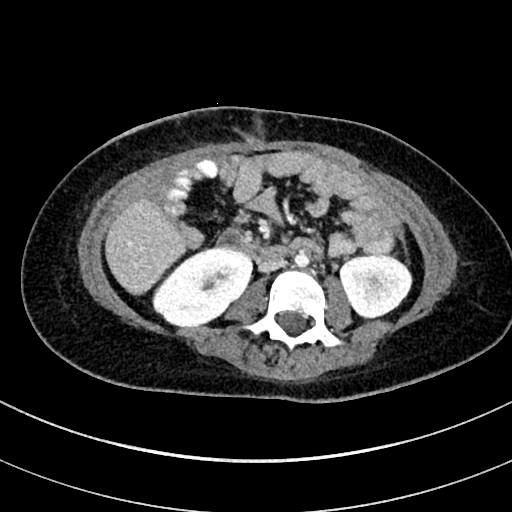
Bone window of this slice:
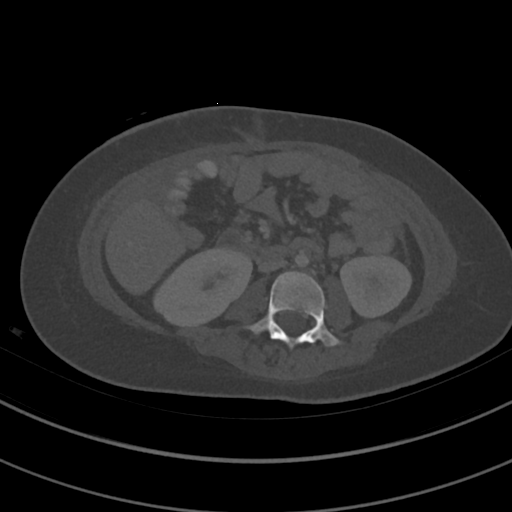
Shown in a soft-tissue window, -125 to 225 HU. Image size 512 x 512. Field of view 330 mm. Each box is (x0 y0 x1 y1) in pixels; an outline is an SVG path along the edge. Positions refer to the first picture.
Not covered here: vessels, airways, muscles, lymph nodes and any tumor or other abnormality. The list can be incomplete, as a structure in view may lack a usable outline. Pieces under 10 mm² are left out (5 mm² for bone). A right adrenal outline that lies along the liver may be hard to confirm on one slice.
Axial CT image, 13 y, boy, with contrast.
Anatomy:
Liver: outline M141 198L150 200L160 209L180 233L185 249L146 291L134 294L113 274L106 256V238L117 216Z. Duodenum: outline M228 228H237L249 241L261 247H268L273 245L285 246L297 237H306L319 245L321 252L315 251L303 245L281 258L269 261H259L252 258L246 252L240 249L216 246L217 239L222 232Z. The small intestine is at outline M285 151L313 154L358 177L392 231V249L388 253L370 254L358 247L353 253L329 258V235L344 232L353 238L352 228L340 217L350 200L332 193L328 197L326 211L313 216L306 203H314L318 197L309 183L303 182L299 174L275 177L266 173L262 175L258 192L275 186L274 199L285 227L279 226L263 212L246 209L237 202L234 189L224 185L218 174L200 180L193 178L187 197L182 200L185 213L179 218L198 229L204 238L199 246L190 249L165 210V194L172 178L203 159L229 155L250 157Z. The right kidney is at outline M220 248L241 252L251 261V272L241 294L223 312L200 325L180 326L169 322L154 309L153 295L156 289L189 257L205 250Z. Left kidney: outline M375 255L387 256L400 262L408 270L411 282L408 292L394 308L381 315L365 317L360 315L350 303L341 280L340 270L349 260Z. The bones are at outline M287 272L304 273L310 276L321 288L324 299L323 325L339 341L338 343L326 345L317 339L313 343L305 341L295 343L290 347L282 340L272 339L267 329L256 333L249 327L267 315L272 285L279 276Z with a hole M285 309L310 314L316 323L311 329L296 338H290L273 319V315L277 311Z. The skin surface is at outline M213 106H243L360 122L396 136L434 161L477 200L510 242V331L480 356L441 375L387 393L337 403L134 389L93 377L58 356L32 327L20 287L26 241L46 199L70 170L114 136L151 120Z.